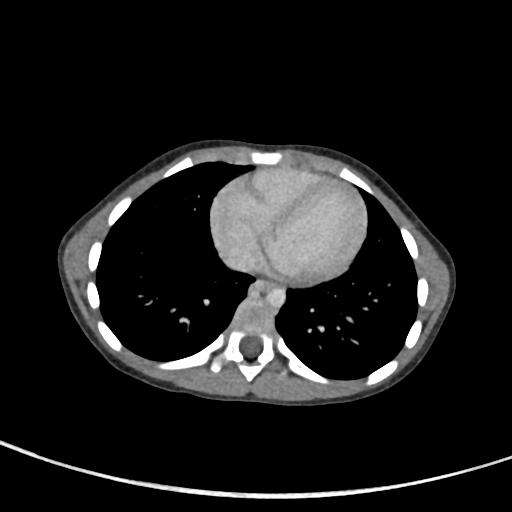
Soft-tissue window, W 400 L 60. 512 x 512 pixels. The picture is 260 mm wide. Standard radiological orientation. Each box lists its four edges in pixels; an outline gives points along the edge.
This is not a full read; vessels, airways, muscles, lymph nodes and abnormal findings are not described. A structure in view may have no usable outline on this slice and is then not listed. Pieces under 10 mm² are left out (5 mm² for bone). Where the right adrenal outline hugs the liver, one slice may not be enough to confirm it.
Transverse CT slice, girl, 4 years old, with contrast.
On this slice:
Right lung: outline (208, 162) (248, 168) (216, 191) (209, 204) (207, 221) (213, 248) (222, 264) (232, 272) (250, 276) (252, 280) (229, 322) (210, 343) (184, 357) (151, 359) (127, 347) (102, 314) (96, 283) (102, 247) (112, 227) (145, 192) (183, 170) with a hole (182, 314) (192, 321) (187, 334) (185, 325) (177, 322). Heart: outline (270, 167) (296, 167) (319, 172) (342, 180) (359, 192) (367, 214) (366, 234) (345, 271) (314, 285) (289, 287) (231, 269) (224, 263) (212, 238) (212, 202) (233, 179). Vertebral canal at left=240, top=337, right=260, bottom=357. The esophagus is at left=249, top=279, right=284, bottom=292. Left lung at outline (363, 193) (381, 205) (401, 235) (415, 272) (417, 306) (403, 344) (386, 363) (366, 375) (339, 379) (327, 377) (302, 361) (286, 344) (276, 326) (276, 317) (288, 303) (289, 290) (313, 290) (338, 280) (352, 269) (368, 237) (368, 206) with a hole (340, 312) (350, 315) (356, 324) (349, 324) with a hole (341, 335) (350, 335) (360, 344) (357, 346) (346, 338) (342, 342) (339, 339). Bone at left=87, top=282, right=99, bottom=307; left=88, top=242, right=101, bottom=270; left=98, top=322, right=120, bottom=350; left=108, top=198, right=130, bottom=224; outline (220, 335) (223, 336) (222, 344) (213, 350) (209, 354) (207, 360) (202, 364) (177, 369) (165, 369) (160, 366) (162, 364) (187, 358) (200, 352) (215, 341); left=164, top=158, right=192, bottom=176; outline (233, 332) (240, 332) (243, 334) (238, 343) (238, 350) (242, 356) (242, 359) (239, 362) (232, 359) (226, 359) (219, 367) (219, 370) (215, 372) (211, 368) (213, 364) (212, 362) (215, 357) (226, 350) (230, 336); outline (263, 335) (271, 339) (273, 357) (250, 380) (248, 380) (239, 367) (241, 365) (260, 365) (258, 357) (263, 351) (264, 347) (262, 337); left=252, top=152, right=281, bottom=164; outline (280, 338) (285, 346) (306, 367) (326, 381) (324, 383) (314, 381) (292, 370) (289, 365) (289, 359) (278, 348) (278, 341); outline (344, 168) (359, 178) (367, 185) (371, 191) (370, 192) (342, 177) (340, 173); left=368, top=361, right=397, bottom=384; left=401, top=229, right=417, bottom=258; left=406, top=321, right=421, bottom=347; left=418, top=279, right=428, bottom=305. Body surface (skin) at outline (204, 140) (303, 144) (347, 154) (377, 173) (440, 241) (454, 267) (453, 298) (430, 347) (408, 374) (379, 392) (350, 401) (278, 405) (216, 400) (161, 389) (119, 370) (97, 350) (78, 325) (62, 287) (58, 269) (62, 239) (80, 217) (137, 170) (170, 150).